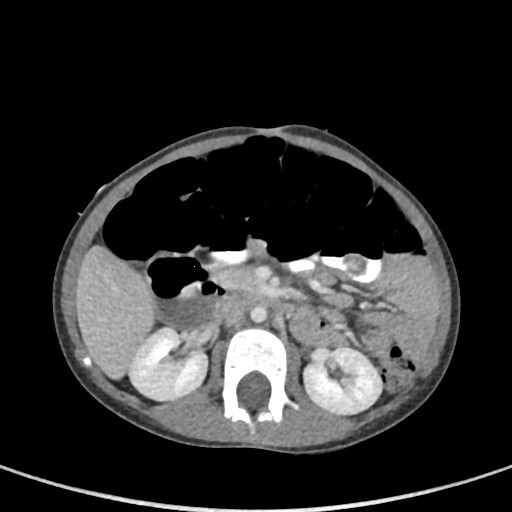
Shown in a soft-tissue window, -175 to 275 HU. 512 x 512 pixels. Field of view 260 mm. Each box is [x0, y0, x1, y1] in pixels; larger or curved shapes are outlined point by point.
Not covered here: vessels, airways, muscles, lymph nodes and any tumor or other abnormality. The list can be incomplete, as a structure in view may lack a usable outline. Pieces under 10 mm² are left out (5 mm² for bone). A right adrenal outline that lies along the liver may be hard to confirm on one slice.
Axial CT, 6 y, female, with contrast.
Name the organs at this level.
Spinal canal, liver, pancreas, duodenum, small intestine, large intestine, right kidney and left kidney.
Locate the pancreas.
Outline 213,266 226,266 250,269 254,273 255,278 260,283 260,287 257,290 253,290 226,285 214,275 210,269.
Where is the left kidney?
Outline 321,347 331,350 339,347 352,348 369,360 382,381 381,392 369,406 356,413 341,414 321,407 310,398 304,387 303,370 310,361 311,351.
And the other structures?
Spinal canal: outline 250,372 262,373 268,379 271,386 269,398 260,405 248,405 241,399 239,395 238,388 240,381 246,374
Liver: outline 93,246 103,248 136,271 143,279 151,301 152,325 129,358 120,379 113,378 97,365 78,324 77,280 84,257
Duodenum: outline 168,253 195,255 224,286 288,302 293,305 293,310 279,312 267,305 242,308 233,303 223,308 215,324 204,329 183,330 172,327 157,315 144,272 151,258
Small intestine: outline 272,203 304,204 326,215 340,228 361,230 382,244 389,243 408,223 418,229 433,267 438,292 435,329 423,358 413,357 396,342 376,356 368,351 362,335 372,328 359,324 359,315 374,311 405,312 366,283 345,281 327,273 300,278 267,261 225,264 208,255 225,216 247,219; outline 301,304 308,305 316,309 333,329 342,333 346,337 348,343 334,346 312,346 298,341 290,330 289,321 293,317 296,307; [375, 184, 402, 210]
Large intestine: outline 256,134 280,136 289,147 302,148 318,156 332,156 361,169 374,181 373,198 401,212 406,217 404,223 388,241 382,242 364,229 340,226 332,217 307,203 278,201 276,197 249,216 221,212 219,227 205,249 165,251 137,263 127,263 105,246 100,234 105,215 143,174 188,154 217,148 225,148 225,152 235,146 245,146 244,140; outline 395,344 401,348 406,356 417,361 419,366 413,381 408,386 399,391 390,392 386,388 384,380 378,369 378,364 381,355 388,348
Right kidney: outline 168,327 172,328 178,336 178,345 169,353 175,359 180,359 194,350 200,350 207,357 207,370 202,382 191,392 177,399 164,401 152,399 140,393 130,380 129,366 141,344 157,330
Skeleton: outline 244,330 264,330 276,337 283,345 285,351 283,387 287,401 277,421 259,418 268,410 272,388 268,378 258,370 246,373 239,380 235,390 237,404 247,413 249,421 233,420 225,415 223,391 228,347 233,337
Outer skin contour: outline 293,125 318,128 349,143 406,188 439,229 451,254 459,285 459,327 443,377 428,398 395,425 357,445 328,453 289,455 253,448 201,447 160,437 130,423 101,404 83,387 70,369 58,341 52,308 53,280 70,230 105,184 180,140 218,128 239,127 269,132